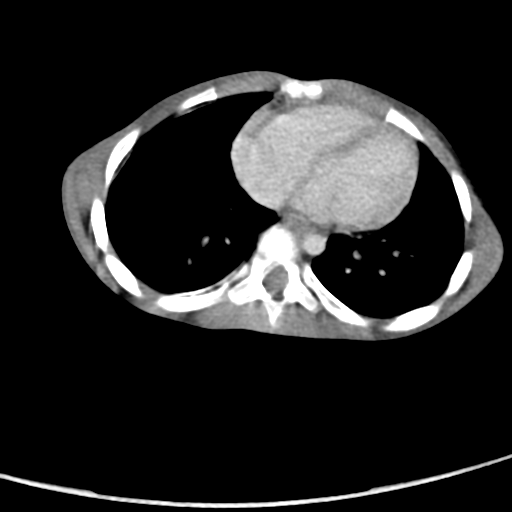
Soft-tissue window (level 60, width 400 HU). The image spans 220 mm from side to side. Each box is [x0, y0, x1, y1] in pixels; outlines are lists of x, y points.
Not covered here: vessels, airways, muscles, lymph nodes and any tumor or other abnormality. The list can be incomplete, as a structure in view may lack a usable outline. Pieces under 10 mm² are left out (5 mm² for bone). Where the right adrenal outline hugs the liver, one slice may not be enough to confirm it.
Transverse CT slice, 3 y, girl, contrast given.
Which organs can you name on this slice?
Spinal canal, right lung, left lung, heart and esophagus.
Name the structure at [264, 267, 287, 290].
Spinal canal.
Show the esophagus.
At [287, 218, 308, 234].
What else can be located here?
Right lung: outline 262,95 267,95 268,99 247,116 229,142 229,164 237,185 274,217 256,231 249,252 215,281 179,291 150,284 126,264 110,238 106,206 114,181 144,139 157,128 225,100 with a hole 204,233 209,233 212,239 201,249 199,238 with a hole 187,255 193,258 194,265 181,268 176,277 175,265 184,261
Left lung: outline 422,149 431,154 451,181 463,227 461,253 443,289 426,303 384,316 362,313 331,292 318,278 312,264 326,250 331,237 361,240 376,234 401,214 410,203 416,187 with a hole 355,247 363,256 360,262 350,256
Heart: outline 299,103 335,104 357,110 393,127 413,144 417,155 413,186 404,205 390,221 370,229 333,227 270,207 244,188 232,162 232,149 238,134 261,112
Bones: [91, 198, 107, 251]; outline 134,130 137,130 137,135 132,146 117,165 109,182 106,185 106,167 113,149 121,139; outline 107,254 110,254 116,258 135,278 137,286 141,293 140,296 137,296 127,290 112,275 105,260; outline 220,280 223,283 225,281 228,283 227,287 220,297 221,299 205,307 187,311 170,311 159,306 156,303 162,296 172,296 195,292 210,286; [182, 88, 216, 108]; outline 274,226 282,228 288,233 296,250 293,262 299,270 300,281 315,301 315,307 310,310 298,301 286,302 273,326 269,322 268,313 261,299 236,304 230,300 227,293 249,275 252,261 259,253 259,244 263,236 with a hole 277,264 283,265 288,272 288,282 283,293 284,299 280,303 274,302 270,298 261,283 264,275; [282, 80, 321, 97]; outline 305,267 307,267 327,291 363,319 366,322 366,324 351,324 342,321 330,312 323,305 316,292 305,282 303,276; [386, 109, 423, 139]; outline 431,305 437,305 438,309 435,315 426,322 406,330 390,330 386,328 399,316 413,310; [446, 252, 472, 295]; [452, 172, 471, 220]
Skin surface: outline 247,71 355,81 404,102 431,121 453,149 499,230 501,260 486,287 459,311 427,329 379,340 316,339 207,329 148,313 111,290 87,264 68,229 62,206 62,183 68,166 87,147 164,98 200,82